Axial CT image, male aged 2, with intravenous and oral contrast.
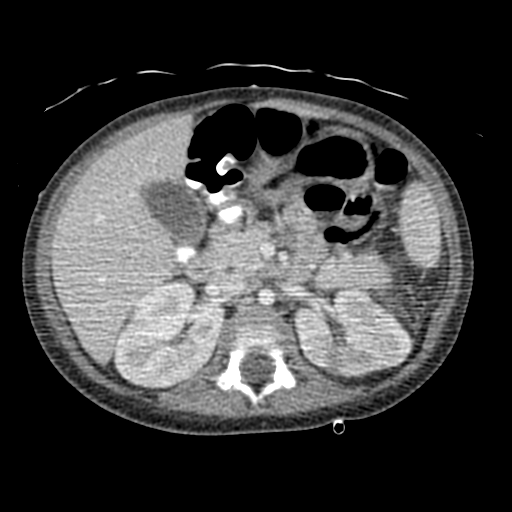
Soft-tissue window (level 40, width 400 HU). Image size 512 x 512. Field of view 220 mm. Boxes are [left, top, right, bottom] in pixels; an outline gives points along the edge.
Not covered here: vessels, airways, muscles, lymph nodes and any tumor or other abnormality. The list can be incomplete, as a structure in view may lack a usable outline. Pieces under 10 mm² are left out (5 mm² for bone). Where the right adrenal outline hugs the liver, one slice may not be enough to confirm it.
Anatomy:
- Spinal canal: outline 254,350 260,350 264,352 271,359 273,364 273,369 270,375 264,381 259,383 253,383 250,381 244,376 240,370 240,365 243,358 250,351
- Liver: outline 186,112 191,114 191,120 181,180 149,179 137,188 139,202 170,236 174,273 144,292 130,309 117,335 111,357 102,365 80,343 54,288 50,256 56,225 71,192 101,156 140,132; outline 264,100 284,102 300,108 319,112 326,115 327,117 313,117 271,104 254,104 255,102
- Gallbladder: outline 151,181 170,181 180,184 192,191 200,200 204,207 205,220 195,237 183,239 176,236 142,202 139,195 140,186
- Spleen: outline 415,181 427,187 435,204 440,223 440,254 433,266 428,269 417,267 410,260 400,234 399,210 401,197 406,187
- Stomach: outline 331,130 353,131 366,142 370,155 370,173 364,181 349,184 310,180 271,207 261,206 253,199 249,189 252,178 284,163 308,140
- Pancreas: outline 261,222 270,222 271,224 270,234 262,241 259,249 259,257 262,262 261,264 257,268 250,271 235,269 228,266 225,261 225,251 229,239 245,226; outline 364,254 378,256 386,263 392,275 391,285 381,288 318,288 314,285 314,276 328,256 350,257
- Duodenum: outline 215,220 221,220 231,226 231,232 223,252 223,260 228,268 243,272 253,272 264,265 300,268 308,270 310,278 302,284 278,279 263,279 256,276 248,276 240,282 225,280 197,281 191,279 184,274 183,270 202,251 208,231
- Small intestine: outline 310,182 353,187 366,184 376,190 386,207 385,225 376,244 353,254 331,251 315,263 297,261 284,241 282,213 286,201
- Large intestine: outline 232,102 280,108 317,119 321,124 317,133 283,161 270,162 256,148 247,161 239,164 245,179 237,189 237,196 253,202 259,214 254,222 238,226 213,217 206,210 202,198 183,178 191,128 211,110; outline 373,140 379,140 384,144 401,150 405,154 409,163 409,171 403,183 399,187 395,189 383,189 374,183 372,176 373,159 370,147 370,142
- Right kidney: outline 177,281 192,287 197,303 218,307 223,312 211,355 199,369 175,384 148,387 132,383 118,372 115,365 118,338 146,293
- Left kidney: outline 343,289 366,293 404,328 412,347 400,364 358,377 347,377 324,369 304,356 295,326 296,310 308,308 320,316 328,325 334,343 342,347 346,341 347,325 334,309 333,299
- Skeleton: outline 240,343 244,350 243,356 240,359 238,365 240,382 246,385 254,394 259,394 268,385 274,382 273,375 276,370 276,360 270,354 273,349 277,349 281,352 281,359 291,374 294,384 289,388 280,386 269,393 266,393 261,401 255,402 248,394 232,385 228,389 223,389 218,384 218,378 228,368 231,352 236,350
- Outer skin contour: outline 245,86 303,89 361,102 399,122 433,153 459,194 469,227 473,278 467,309 455,342 436,371 410,395 379,413 312,429 251,434 192,435 147,427 111,413 88,399 59,373 44,352 30,321 23,292 22,256 28,224 40,193 56,170 82,142 110,121 164,98